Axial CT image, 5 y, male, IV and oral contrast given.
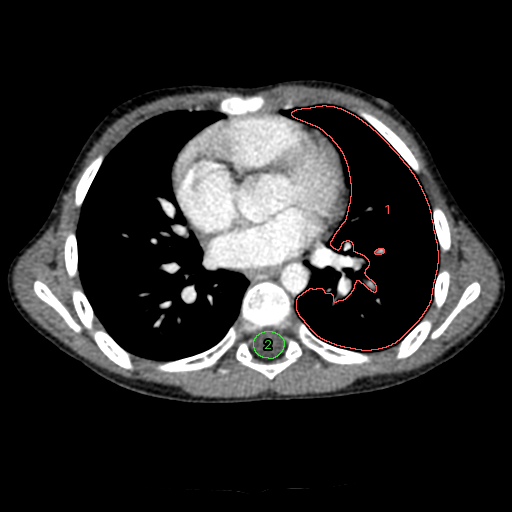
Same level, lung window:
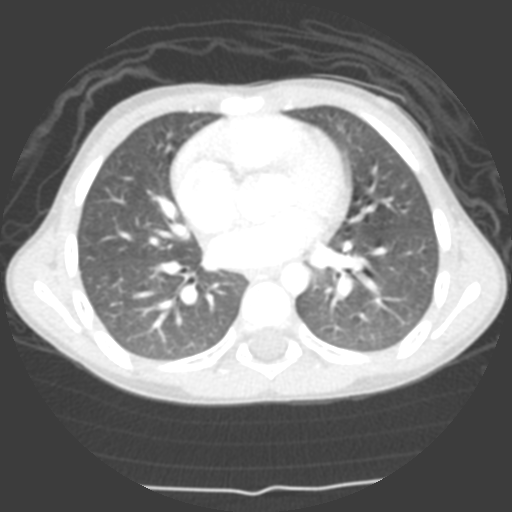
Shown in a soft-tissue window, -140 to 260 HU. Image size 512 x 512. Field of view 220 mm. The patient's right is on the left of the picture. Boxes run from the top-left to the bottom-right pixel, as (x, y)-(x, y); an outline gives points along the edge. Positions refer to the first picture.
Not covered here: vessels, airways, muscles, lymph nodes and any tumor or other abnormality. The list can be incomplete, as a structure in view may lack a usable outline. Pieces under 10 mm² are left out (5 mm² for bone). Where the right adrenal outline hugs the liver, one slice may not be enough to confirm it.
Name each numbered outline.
1: left lung
2: vertebral canal
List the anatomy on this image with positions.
Right lung: outline (171, 112) (210, 112) (216, 118) (194, 133) (176, 153) (169, 172) (173, 198) (156, 198) (169, 229) (164, 235) (193, 239) (201, 253) (197, 269) (184, 269) (174, 260) (158, 266) (158, 270) (175, 276) (179, 282) (175, 295) (164, 300) (159, 307) (166, 311) (178, 302) (186, 305) (195, 303) (199, 295) (197, 278) (200, 272) (236, 273) (245, 279) (246, 284) (237, 314) (217, 342) (180, 357) (152, 358) (122, 346) (95, 312) (80, 274) (77, 235) (86, 196) (107, 157) (136, 128)
Heart: outline (264, 114) (309, 126) (330, 143) (344, 172) (341, 210) (326, 236) (294, 257) (268, 266) (225, 267) (205, 251) (191, 220) (181, 207) (173, 186) (174, 168) (185, 146) (209, 126) (228, 118)
Vertebral canal: outline (264, 331) (275, 332) (279, 334) (284, 340) (284, 346) (282, 351) (273, 358) (262, 357) (258, 355) (254, 350) (254, 338) (256, 335)
Esophagus: (263, 267)-(280, 275)
Left lung: outline (322, 105) (341, 108) (375, 130) (414, 174) (431, 212) (438, 250) (431, 300) (419, 320) (399, 340) (378, 349) (361, 350) (326, 341) (309, 328) (296, 310) (297, 297) (309, 288) (322, 288) (333, 295) (335, 302) (351, 292) (356, 280) (372, 291) (376, 290) (375, 284) (364, 273) (368, 260) (353, 251) (350, 241) (344, 241) (338, 250) (330, 245) (346, 218) (350, 202) (351, 184) (344, 156) (321, 129) (291, 115) (296, 109)
Bone: outline (37, 281) (44, 284) (65, 308) (71, 318) (79, 326) (80, 328) (78, 331) (75, 331) (69, 326) (64, 318) (52, 306) (37, 295) (34, 290) (34, 284); (64, 235)-(77, 275); (73, 291)-(92, 328); (75, 158)-(101, 204); outline (99, 331) (108, 335) (127, 354) (131, 366) (129, 368) (125, 368) (117, 364) (101, 350) (94, 336) (95, 333); outline (232, 328) (235, 333) (235, 338) (233, 342) (212, 364) (199, 369) (186, 371) (166, 371) (160, 368) (165, 364) (195, 356) (208, 351) (220, 343); (221, 98)-(261, 114); outline (291, 341) (295, 342) (298, 345) (301, 354) (272, 378) (269, 378) (260, 371) (245, 365) (236, 356) (238, 348) (242, 344) (245, 344) (251, 356) (250, 360) (253, 363) (262, 365) (281, 363) (287, 359) (286, 352); outline (263, 282) (274, 284) (282, 290) (287, 299) (289, 311) (277, 324) (266, 324) (254, 327) (255, 325) (243, 315) (243, 304) (248, 291) (257, 284); outline (302, 325) (307, 329) (312, 336) (319, 341) (339, 349) (360, 354) (365, 356) (367, 360) (360, 363) (349, 364) (341, 364) (327, 360) (314, 349) (303, 342) (299, 332) (300, 327); outline (363, 114) (367, 114) (381, 122) (405, 144) (417, 162) (417, 169) (413, 168) (408, 163) (391, 143); outline (424, 321) (427, 321) (430, 324) (429, 331) (424, 340) (411, 354) (405, 357) (398, 357) (401, 343) (418, 325); outline (474, 282) (476, 282) (480, 288) (476, 298) (463, 307) (455, 315) (446, 328) (437, 337) (433, 338) (432, 334) (441, 326) (457, 306) (467, 287); (434, 210)-(450, 249); (435, 272)-(449, 306)
Body surface (skin): outline (296, 80) (332, 82) (376, 96) (401, 112) (424, 140) (447, 187) (494, 252) (506, 279) (505, 293) (497, 311) (470, 343) (428, 372) (376, 391) (313, 399) (196, 403) (153, 397) (117, 385) (63, 352) (26, 321) (8, 289) (11, 264) (48, 215) (86, 141) (110, 112) (136, 96) (163, 88) (254, 86)